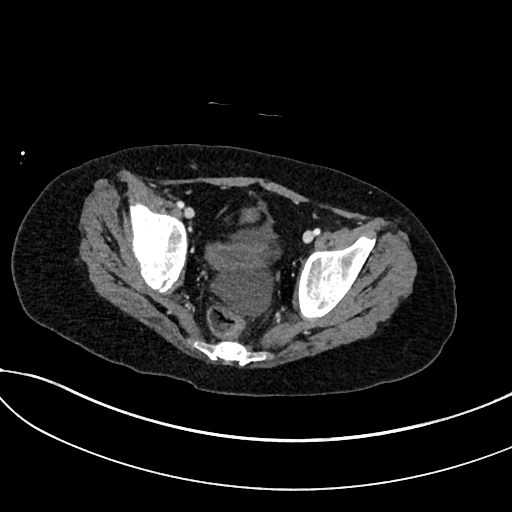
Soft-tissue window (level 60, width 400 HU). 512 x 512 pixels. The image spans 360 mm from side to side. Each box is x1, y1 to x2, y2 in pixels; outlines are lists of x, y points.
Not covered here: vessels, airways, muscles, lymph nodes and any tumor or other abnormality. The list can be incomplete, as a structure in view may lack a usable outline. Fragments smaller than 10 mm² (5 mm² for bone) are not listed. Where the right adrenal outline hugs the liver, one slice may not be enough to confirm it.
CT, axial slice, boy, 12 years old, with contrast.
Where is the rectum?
Outline [212, 305, 221, 305, 228, 307, 245, 321, 243, 331, 237, 338, 232, 340, 224, 340, 216, 337, 212, 333, 206, 318, 207, 310].
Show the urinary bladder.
Outline [212, 241, 263, 241, 268, 247, 267, 264, 261, 269, 238, 270, 231, 272, 219, 271, 204, 257, 205, 246, 208, 242]; outline [244, 207, 257, 208, 261, 213, 261, 217, 256, 221, 238, 225, 237, 221, 240, 209].
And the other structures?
Large intestine: x1=224 y1=212 x2=236 y2=226
Bones: outline [137, 204, 145, 206, 154, 213, 175, 218, 183, 225, 185, 231, 184, 263, 177, 278, 165, 291, 150, 286, 141, 274, 140, 262, 133, 249, 134, 235, 130, 212, 130, 207]; outline [196, 342, 196, 344, 199, 347, 206, 349, 210, 353, 214, 350, 213, 347, 222, 342, 235, 342, 242, 346, 248, 352, 246, 356, 247, 358, 261, 357, 263, 355, 265, 357, 263, 359, 251, 360, 243, 365, 241, 365, 239, 361, 235, 359, 227, 360, 219, 356, 217, 356, 215, 359, 211, 359, 207, 354, 195, 346, 194, 344]; outline [362, 236, 375, 241, 349, 289, 327, 313, 322, 316, 306, 317, 300, 309, 298, 290, 302, 271, 308, 258, 318, 251, 345, 249]
Skin surface: outline [154, 144, 233, 146, 283, 156, 338, 170, 397, 199, 425, 227, 453, 276, 455, 324, 438, 355, 426, 367, 408, 377, 362, 391, 302, 397, 247, 397, 211, 393, 175, 379, 117, 365, 35, 322, 20, 302, 11, 269, 16, 234, 33, 202, 53, 179, 71, 168, 119, 150]